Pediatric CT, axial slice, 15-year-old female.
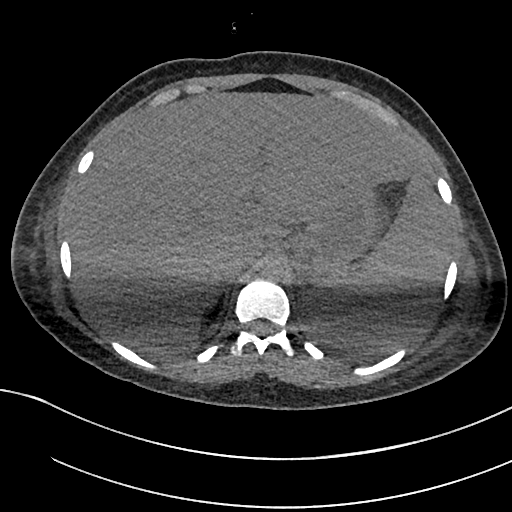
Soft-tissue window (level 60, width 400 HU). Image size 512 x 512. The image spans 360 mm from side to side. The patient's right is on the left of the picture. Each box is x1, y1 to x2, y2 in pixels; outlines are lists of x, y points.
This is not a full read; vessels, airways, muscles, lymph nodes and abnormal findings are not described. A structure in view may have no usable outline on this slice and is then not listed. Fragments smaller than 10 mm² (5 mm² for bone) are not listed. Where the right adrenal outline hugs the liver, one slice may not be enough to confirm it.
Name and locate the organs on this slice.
[{"structure": "spinal canal", "location": ["x1=250 y1=318 x2=274 y2=336"]},
{"structure": "liver", "location": ["outline [214, 93, 292, 94, 342, 102, 373, 116, 410, 139, 429, 162, 435, 179, 415, 171, 402, 181, 342, 187, 292, 234, 265, 250, 232, 283, 209, 297, 201, 313, 201, 337, 191, 355, 179, 361, 156, 363, 102, 336, 82, 316, 72, 287, 68, 240, 70, 212, 80, 182, 98, 151, 112, 137, 156, 110, 194, 96]"]},
{"structure": "spleen", "location": ["outline [418, 174, 428, 179, 446, 206, 451, 234, 442, 300, 436, 321, 424, 342, 410, 353, 402, 347, 378, 361, 368, 362, 306, 339, 300, 318, 304, 291, 340, 278, 376, 248, 391, 229, 410, 181]"]},
{"structure": "stomach", "location": ["outline [352, 187, 367, 187, 374, 191, 374, 245, 342, 275, 318, 284, 305, 285, 292, 265, 290, 245, 305, 224, 329, 200]"]},
{"structure": "right adrenal gland", "location": ["outline [226, 287, 230, 288, 227, 309, 223, 320, 215, 321, 220, 311, 222, 298, 219, 298, 214, 307, 210, 307, 208, 304, 211, 298, 217, 292]"]},
{"structure": "skeleton", "location": ["x1=60 y1=242 x2=70 y2=276", "x1=78 y1=152 x2=93 y2=172", "outline [114, 343, 119, 344, 130, 350, 141, 359, 152, 365, 153, 367, 140, 365, 124, 357, 114, 348]", "outline [173, 89, 178, 90, 179, 92, 174, 98, 167, 100, 164, 103, 160, 103, 155, 107, 151, 105, 150, 103, 157, 96]", "x1=187 y1=85 x2=206 y2=93", "x1=198 y1=346 x2=217 y2=362", "outline [282, 330, 285, 330, 285, 337, 288, 341, 289, 347, 292, 352, 291, 355, 289, 355, 287, 351, 278, 343, 273, 341, 268, 343, 263, 353, 261, 354, 258, 352, 256, 345, 252, 340, 246, 342, 241, 347, 238, 355, 234, 355, 231, 352, 231, 347, 238, 340, 240, 334, 243, 331, 254, 335, 260, 340, 263, 340, 269, 336, 274, 336]", "x1=236 y1=280 x2=288 y2=325", "x1=305 y1=342 x2=322 y2=359", "outline [335, 92, 342, 92, 356, 96, 370, 102, 373, 105, 375, 104, 379, 106, 395, 118, 397, 125, 389, 124, 376, 115, 368, 113, 355, 105, 343, 102, 340, 99, 339, 100, 333, 95]", "outline [402, 350, 404, 353, 403, 355, 393, 365, 365, 375, 361, 375, 355, 372, 355, 370, 358, 368, 371, 367]", "x1=438 y1=178 x2=451 y2=203", "outline [452, 262, 456, 266, 456, 276, 453, 286, 446, 297, 444, 287, 445, 281, 449, 267]"]},
{"structure": "outer skin contour", "location": ["outline [261, 50, 332, 58, 390, 80, 429, 115, 465, 169, 497, 241, 510, 295, 501, 324, 489, 344, 468, 363, 442, 379, 396, 397, 330, 409, 284, 411, 197, 403, 121, 381, 77, 357, 32, 316, 18, 294, 12, 277, 10, 252, 20, 211, 36, 179, 72, 133, 123, 84, 153, 66, 182, 58, 221, 58]"]}]